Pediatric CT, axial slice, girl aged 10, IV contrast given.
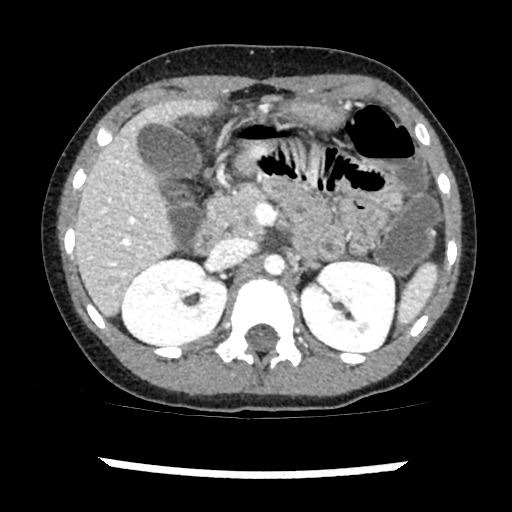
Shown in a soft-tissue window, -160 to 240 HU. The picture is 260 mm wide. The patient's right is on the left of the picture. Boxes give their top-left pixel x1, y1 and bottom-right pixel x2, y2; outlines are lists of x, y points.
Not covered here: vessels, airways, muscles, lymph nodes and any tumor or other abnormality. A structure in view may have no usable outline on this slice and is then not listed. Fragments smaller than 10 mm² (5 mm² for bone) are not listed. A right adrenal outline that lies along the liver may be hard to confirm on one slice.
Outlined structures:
The spinal canal is at outline [259, 324, 264, 324, 271, 327, 277, 337, 275, 343, 267, 350, 255, 349, 250, 344, 247, 338, 250, 329]. The liver is at outline [198, 99, 215, 100, 217, 110, 205, 117, 149, 121, 136, 132, 139, 159, 159, 184, 175, 248, 141, 268, 126, 284, 117, 312, 107, 316, 90, 296, 76, 255, 77, 215, 92, 167, 102, 151, 139, 113, 157, 104]. Gallbladder at outline [148, 123, 165, 123, 173, 126, 195, 143, 201, 154, 201, 166, 194, 176, 167, 178, 154, 173, 147, 167, 138, 151, 137, 135, 140, 129]. Spleen: outline [426, 263, 432, 263, 436, 267, 437, 278, 433, 290, 419, 313, 407, 323, 400, 324, 398, 322, 398, 313, 402, 294, 419, 268]. Stomach: outline [283, 100, 302, 100, 331, 106, 339, 110, 344, 115, 343, 123, 337, 129, 321, 129, 313, 127, 292, 115, 278, 111, 277, 105]. Pancreas at outline [243, 182, 254, 184, 263, 196, 263, 200, 256, 203, 253, 207, 255, 219, 264, 228, 263, 238, 260, 241, 245, 236, 223, 238, 225, 234, 224, 229, 206, 215, 206, 205, 209, 198, 234, 197, 238, 192, 239, 185]. The duodenum is at outline [203, 218, 217, 225, 223, 231, 223, 234, 221, 238, 209, 250, 207, 255, 196, 255, 194, 253, 195, 233, 199, 221]. Small intestine: outline [256, 124, 285, 130, 298, 129, 325, 139, 356, 160, 378, 168, 394, 179, 403, 192, 405, 204, 377, 233, 365, 254, 350, 252, 353, 230, 349, 228, 343, 233, 343, 257, 314, 260, 301, 255, 288, 235, 278, 204, 262, 185, 262, 175, 259, 172, 240, 175, 232, 167, 235, 133, 240, 128] with a hole [339, 189, 346, 194, 338, 201, 340, 217, 332, 224, 327, 205, 309, 192, 329, 193]. Large intestine: outline [168, 181, 175, 181, 184, 184, 187, 187, 193, 201, 200, 210, 200, 215, 195, 227, 191, 250, 189, 253, 184, 252, 178, 247, 178, 239, 162, 187, 162, 182]; outline [187, 118, 201, 120, 207, 123, 210, 128, 210, 133, 205, 137, 192, 137, 184, 131, 178, 124, 180, 120]; outline [370, 103, 383, 106, 411, 132, 427, 164, 426, 190, 440, 209, 439, 222, 429, 230, 432, 247, 428, 255, 405, 275, 399, 275, 380, 263, 376, 254, 390, 222, 407, 205, 408, 196, 389, 171, 353, 152, 344, 130, 349, 115]. The left adrenal gland is at x1=301 y1=261 x2=320 y2=268. The right kidney is at outline [172, 259, 193, 262, 207, 275, 221, 281, 226, 289, 225, 305, 215, 327, 193, 341, 175, 346, 146, 343, 135, 337, 124, 324, 122, 299, 139, 273, 153, 264]. The left kidney is at outline [338, 261, 374, 264, 393, 277, 391, 323, 383, 344, 373, 351, 336, 349, 318, 339, 305, 321, 300, 304, 301, 291, 324, 266]. The bones are at x1=64 y1=230 x2=74 y2=252; x1=73 y1=170 x2=85 y2=187; x1=88 y1=306 x2=103 y2=327; x1=98 y1=129 x2=111 y2=145; x1=157 y1=347 x2=180 y2=357; outline [253, 281, 274, 282, 283, 289, 293, 318, 293, 343, 299, 353, 296, 364, 287, 359, 272, 363, 278, 355, 276, 345, 279, 335, 272, 326, 262, 322, 251, 326, 244, 335, 247, 344, 245, 353, 252, 358, 250, 362, 237, 357, 225, 361, 218, 353, 218, 347, 232, 331, 232, 312, 238, 292, 245, 284]; x1=342 y1=353 x2=363 y2=363; x1=411 y1=316 x2=427 y2=335; x1=416 y1=124 x2=429 y2=143; x1=438 y1=174 x2=449 y2=192; x1=448 y1=242 x2=456 y2=262. The skin surface is at outline [206, 44, 317, 46, 376, 60, 397, 72, 414, 88, 455, 145, 469, 177, 475, 210, 473, 280, 465, 309, 450, 340, 423, 370, 407, 382, 345, 407, 321, 411, 217, 413, 182, 409, 144, 401, 115, 386, 89, 361, 70, 333, 50, 290, 42, 255, 42, 212, 56, 164, 83, 120, 119, 78, 160, 54].